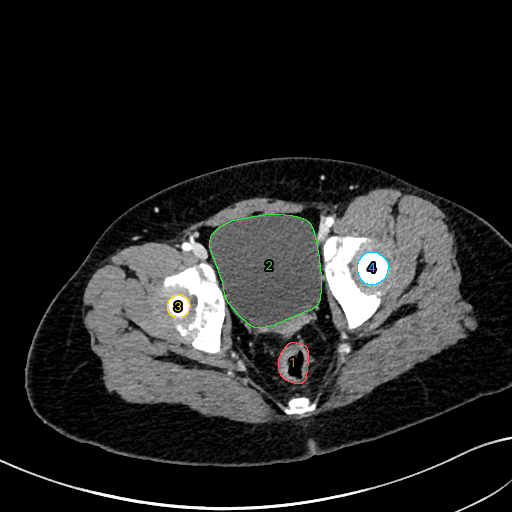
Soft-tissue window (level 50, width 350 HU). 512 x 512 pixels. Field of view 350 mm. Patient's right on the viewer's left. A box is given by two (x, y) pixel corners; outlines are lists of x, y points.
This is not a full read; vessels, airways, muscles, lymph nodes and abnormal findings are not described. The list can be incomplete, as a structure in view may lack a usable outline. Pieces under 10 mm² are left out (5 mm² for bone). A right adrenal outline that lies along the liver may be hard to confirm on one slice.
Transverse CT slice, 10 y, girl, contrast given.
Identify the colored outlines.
1: rectum
2: bladder
3: head of the right femur
4: head of the left femur
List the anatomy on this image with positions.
Bladder: outline (263, 214) (297, 216) (311, 224) (319, 255) (321, 293) (318, 304) (312, 309) (274, 325) (253, 327) (227, 302) (209, 240) (219, 226) (231, 220)
Rectum: (278, 342)-(308, 383)
Head of the right femur: (167, 294)-(190, 317)
Head of the left femur: (357, 252)-(388, 285)
Remaining bones: outline (203, 263) (213, 270) (214, 283) (221, 292) (224, 302) (219, 350) (216, 352) (198, 349) (192, 344) (199, 330) (196, 327) (191, 329) (188, 327) (197, 317) (197, 296) (190, 293) (186, 287) (180, 286) (177, 283) (172, 286) (164, 284) (166, 278) (188, 268) (195, 268) (200, 280) (208, 281) (200, 267) (200, 264); (177, 325)-(186, 336); (285, 398)-(315, 413); outline (348, 236) (366, 239) (359, 245) (346, 264) (349, 275) (361, 292) (366, 295) (374, 294) (380, 300) (374, 312) (355, 327) (349, 326) (342, 306) (330, 289) (325, 271) (328, 262) (325, 259) (323, 248) (326, 241) (331, 237) (341, 239)
Body surface (skin): outline (283, 157) (326, 158) (377, 168) (463, 206) (510, 240) (511, 388) (480, 397) (384, 439) (300, 463) (249, 469) (179, 467) (127, 459) (93, 445) (72, 441) (46, 424) (33, 410) (26, 392) (24, 374) (30, 345) (50, 303) (103, 232) (128, 209) (174, 184) (245, 162)